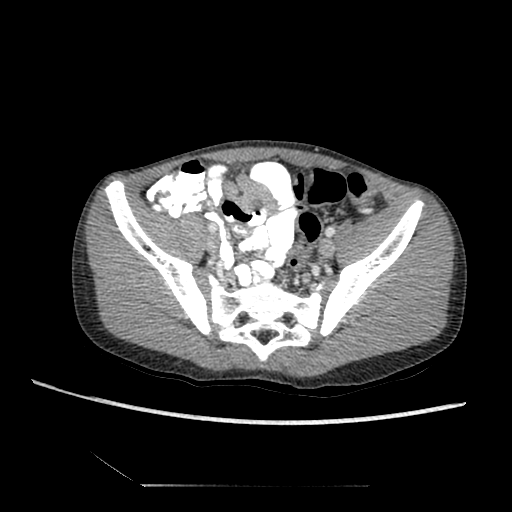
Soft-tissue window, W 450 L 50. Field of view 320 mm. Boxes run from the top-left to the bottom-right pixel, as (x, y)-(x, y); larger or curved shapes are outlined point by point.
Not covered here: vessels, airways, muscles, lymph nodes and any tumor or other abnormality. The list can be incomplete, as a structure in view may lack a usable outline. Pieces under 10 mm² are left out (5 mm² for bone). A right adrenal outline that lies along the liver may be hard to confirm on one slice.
Axial CT image, 10-year-old boy.
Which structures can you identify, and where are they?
- Small intestine: outline (190, 159) (207, 160) (234, 172) (263, 161) (277, 162) (287, 169) (293, 199) (293, 237) (283, 257) (283, 268) (277, 275) (243, 286) (224, 266) (219, 253) (221, 236) (215, 222) (198, 211) (173, 215) (160, 202) (146, 198) (147, 190) (158, 178); about 43.7 cm² on this slice
- Large intestine: (152, 203)-(163, 212); outline (309, 166) (330, 168) (342, 173) (352, 170) (361, 172) (369, 178) (377, 195) (374, 209) (370, 213) (360, 211) (348, 198) (332, 206) (311, 207) (311, 210) (321, 216) (324, 233) (305, 268) (295, 272) (285, 264) (286, 256) (294, 243) (298, 216) (292, 186) (296, 172); about 18.2 cm² on this slice
- Skeleton: outline (114, 181) (123, 184) (132, 214) (146, 235) (166, 253) (191, 264) (191, 273) (206, 301) (209, 333) (202, 333) (186, 316) (158, 270) (119, 230) (105, 191) (106, 187); outline (209, 275) (229, 293) (266, 280) (301, 298) (318, 293) (321, 301) (317, 325) (313, 329) (306, 329) (310, 334) (309, 341) (305, 345) (281, 346) (261, 360) (248, 345) (221, 339) (221, 326) (211, 319) (212, 287) with a hole (240, 311) (246, 311) (254, 320) (235, 328) (232, 321) with a hole (285, 311) (290, 311) (298, 321) (291, 329) (277, 321) with a hole (260, 329) (271, 329) (278, 334) (263, 345) (251, 334) (253, 330); outline (416, 200) (421, 201) (423, 205) (404, 250) (366, 288) (363, 296) (345, 313) (342, 320) (327, 335) (321, 334) (320, 328) (326, 303) (339, 281) (341, 271) (347, 265) (369, 255) (391, 233)
- Outer skin contour: outline (238, 140) (280, 140) (320, 146) (424, 186) (434, 193) (453, 217) (465, 253) (465, 302) (461, 324) (453, 340) (431, 359) (384, 379) (363, 385) (316, 390) (261, 381) (196, 381) (146, 369) (94, 344) (78, 321) (72, 290) (74, 237) (84, 205) (94, 188) (114, 172)